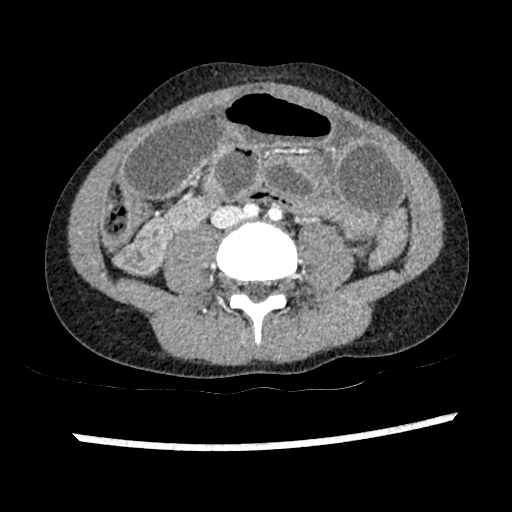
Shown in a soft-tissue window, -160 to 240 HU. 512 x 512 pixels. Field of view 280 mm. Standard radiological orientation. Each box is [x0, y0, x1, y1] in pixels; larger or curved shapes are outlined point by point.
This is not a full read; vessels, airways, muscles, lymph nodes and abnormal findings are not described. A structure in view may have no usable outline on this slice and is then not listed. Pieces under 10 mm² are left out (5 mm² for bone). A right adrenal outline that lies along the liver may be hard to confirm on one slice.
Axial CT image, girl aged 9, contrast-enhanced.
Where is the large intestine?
At [99, 175, 145, 251]; outline 260,188 301,202 339,203 362,215 374,218 404,207 407,211 409,230 407,244 393,261 379,269 371,269 367,265 367,258 374,244 371,241 347,239 334,221 324,217 298,215 275,202 257,203 251,200 240,202 244,196.
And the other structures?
- Small intestine: outline 258,90 331,116 336,122 336,129 330,143 336,148 363,137 385,144 403,174 405,191 401,203 388,213 373,216 339,201 301,200 268,187 256,187 220,205 196,228 173,232 154,275 138,276 117,267 111,256 128,245 148,220 163,216 178,200 199,192 210,164 208,161 177,194 160,200 145,199 132,192 120,176 120,164 130,147 158,126 215,110 239,94
- Bones: outline 258,223 278,228 293,242 297,264 291,275 269,280 239,280 228,276 218,266 216,255 223,239 243,225; outline 235,294 243,294 254,303 262,302 271,295 281,294 285,299 285,304 283,307 274,308 263,317 259,343 257,343 255,340 253,320 241,308 233,308 230,306 231,297
- Skin surface: outline 212,62 260,66 305,62 337,70 372,93 436,159 462,207 469,261 465,287 457,307 431,336 394,354 346,357 301,373 197,379 154,373 117,363 88,349 64,327 50,301 45,278 48,228 63,189 94,148 154,89 184,70